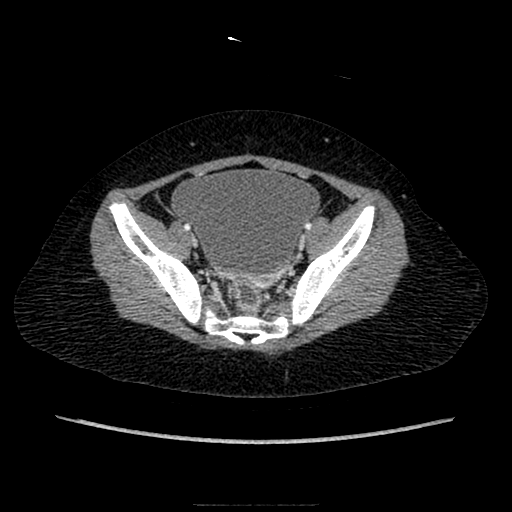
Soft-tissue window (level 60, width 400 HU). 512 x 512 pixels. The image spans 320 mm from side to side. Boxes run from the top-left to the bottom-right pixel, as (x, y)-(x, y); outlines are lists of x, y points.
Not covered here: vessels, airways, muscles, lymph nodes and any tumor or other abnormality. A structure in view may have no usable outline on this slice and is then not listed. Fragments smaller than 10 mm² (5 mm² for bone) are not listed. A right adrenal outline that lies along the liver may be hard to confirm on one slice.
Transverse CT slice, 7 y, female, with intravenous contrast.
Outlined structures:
[{"structure": "large intestine", "location": ["outline (237, 280) (249, 282) (257, 288) (261, 298) (261, 305) (257, 310) (251, 312) (242, 312) (237, 308) (234, 301) (232, 290) (232, 284)"]},
{"structure": "urinary bladder", "location": ["outline (231, 170) (284, 174) (308, 183) (318, 194) (319, 206) (303, 225) (293, 257) (276, 275) (250, 277) (219, 272) (207, 259) (194, 229) (172, 208) (172, 194) (179, 184)"]},
{"structure": "bones", "location": ["outline (120, 203) (125, 204) (138, 227) (151, 242) (159, 250) (179, 260) (196, 280) (201, 304) (199, 317) (195, 322) (184, 316) (171, 296) (163, 289) (149, 266) (126, 245) (110, 209) (111, 205)", "outline (208, 310) (221, 321) (226, 321) (238, 316) (251, 316) (271, 323) (282, 316) (287, 320) (287, 333) (282, 337) (268, 338) (261, 343) (253, 343) (252, 339) (257, 337) (259, 335) (258, 333) (233, 331) (232, 333) (243, 341) (243, 343) (239, 344) (229, 340) (223, 335) (212, 334) (206, 330) (205, 322) (207, 319) (206, 313)", "outline (368, 206) (373, 207) (373, 219) (370, 233) (364, 245) (338, 274) (336, 280) (331, 284) (333, 286) (329, 287) (310, 316) (301, 323) (293, 323) (292, 302) (298, 282) (308, 266) (316, 258) (331, 250) (353, 225) (364, 208)"]},
{"structure": "skin surface", "location": ["outline (244, 109) (288, 112) (328, 124) (380, 154) (405, 176) (421, 207) (474, 263) (487, 289) (483, 316) (448, 361) (423, 373) (320, 395) (218, 397) (115, 381) (60, 361) (24, 339) (14, 317) (16, 291) (61, 212) (77, 191) (105, 166) (167, 128) (214, 112)"]}]